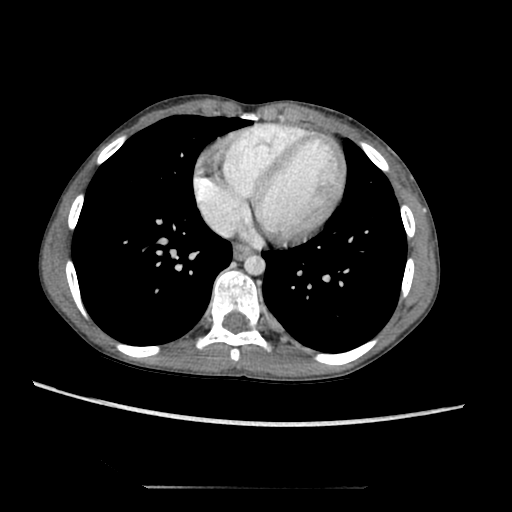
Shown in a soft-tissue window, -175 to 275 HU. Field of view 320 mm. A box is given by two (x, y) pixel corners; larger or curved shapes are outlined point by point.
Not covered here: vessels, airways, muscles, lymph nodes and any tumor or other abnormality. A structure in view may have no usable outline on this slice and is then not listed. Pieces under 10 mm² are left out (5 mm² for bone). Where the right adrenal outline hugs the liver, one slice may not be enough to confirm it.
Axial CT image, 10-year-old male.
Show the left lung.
Outline (346, 139) (389, 182) (399, 208) (407, 250) (397, 302) (385, 324) (356, 347) (331, 352) (301, 343) (268, 308) (262, 291) (266, 271) (263, 253) (305, 244) (329, 223) (344, 201) (348, 178) (344, 153) with a hole (324, 273) (332, 277) (327, 284) (321, 280); 68.0 cm².
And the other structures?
Spinal canal: (224, 312)-(246, 333)
Right lung: outline (171, 116) (240, 118) (248, 122) (217, 135) (205, 144) (195, 158) (191, 174) (195, 207) (203, 223) (231, 245) (231, 260) (213, 279) (207, 305) (190, 329) (164, 343) (133, 345) (108, 334) (88, 312) (72, 258) (72, 239) (86, 191) (98, 169) (135, 134) with a hole (162, 235) (170, 241) (167, 246) (150, 245) with a hole (169, 247) (177, 249) (179, 261) (184, 263) (180, 272) (173, 268) (175, 262) (169, 258) with a hole (157, 249) (166, 252) (157, 256) (154, 253) with a hole (196, 249) (200, 252) (190, 261) (187, 255); 98.1 cm²
Heart: outline (265, 122) (298, 124) (329, 136) (343, 156) (345, 184) (334, 211) (309, 234) (285, 245) (254, 247) (221, 235) (208, 225) (196, 202) (194, 169) (202, 152) (219, 138); 59.4 cm²
Esophagus: (233, 243)-(249, 261)
Bones: outline (68, 262) (72, 264) (75, 271) (75, 276) (79, 290) (79, 298) (85, 315) (77, 306) (68, 284) (66, 275) (66, 265); outline (80, 195) (82, 196) (81, 208) (77, 217) (77, 221) (75, 225) (71, 228) (68, 224) (69, 212) (74, 200); outline (121, 137) (123, 137) (123, 141) (120, 146) (106, 159) (99, 163) (97, 160) (101, 151) (109, 144); (118, 345)-(158, 357); outline (231, 271) (239, 272) (252, 281) (256, 289) (259, 312) (256, 322) (252, 325) (244, 313) (234, 308) (223, 316) (221, 326) (233, 334) (256, 330) (265, 341) (266, 347) (254, 343) (232, 345) (223, 341) (212, 342) (201, 348) (197, 346) (199, 340) (210, 332) (214, 324) (211, 305) (216, 282) (222, 274); (231, 349)-(239, 360); (243, 114)-(255, 119); outline (372, 341) (375, 341) (375, 343) (365, 353) (345, 364) (325, 364) (316, 359) (316, 357) (319, 354) (341, 354) (358, 348); outline (363, 143) (371, 146) (382, 156) (388, 166) (386, 170) (380, 168) (371, 160) (362, 146); (401, 206)-(415, 236); (402, 259)-(414, 296)
Skin surface: outline (190, 94) (210, 94) (246, 104) (293, 100) (330, 108) (367, 128) (402, 161) (419, 187) (433, 220) (439, 252) (439, 283) (426, 315) (395, 345) (362, 368) (330, 381) (267, 383) (240, 378) (188, 377) (147, 371) (110, 359) (88, 343) (54, 308) (42, 288) (38, 259) (44, 232) (67, 184) (89, 157) (138, 113) (163, 100)